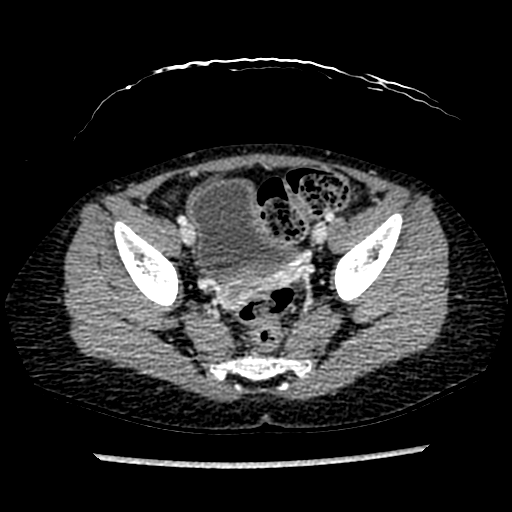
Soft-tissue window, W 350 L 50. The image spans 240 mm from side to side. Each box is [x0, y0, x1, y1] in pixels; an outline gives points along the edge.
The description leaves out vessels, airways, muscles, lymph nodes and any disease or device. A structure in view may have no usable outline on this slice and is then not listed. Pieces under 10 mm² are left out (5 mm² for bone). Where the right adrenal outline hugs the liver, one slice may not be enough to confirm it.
Transverse CT slice, female aged 5, with intravenous and oral contrast.
Structures:
[{"structure": "bladder", "location": ["outline 230,180 246,182 251,186 252,212 257,229 287,255 262,270 234,277 213,278 204,274 199,262 197,232 189,201 200,188"]},
{"structure": "uterus with cervix", "location": ["outline 292,260 298,261 302,266 299,276 294,282 286,285 270,284 259,287 237,302 228,306 225,306 220,302 218,296 218,283 247,278"]},
{"structure": "rectum", "location": ["outline 278,287 292,289 294,296 278,341 270,349 259,350 250,344 245,333 232,318 230,312 256,292"]},
{"structure": "large bowel", "location": ["outline 303,166 320,166 342,174 355,185 356,193 345,206 312,225 304,238 288,244 276,243 261,231 255,221 258,188 272,174"]},
{"structure": "bone", "location": ["outline 117,222 127,226 171,263 178,282 176,296 169,305 162,305 151,300 132,279 116,243 114,228", "outline 249,357 252,359 257,358 266,360 278,360 281,358 293,361 307,361 312,364 312,367 310,371 306,371 302,376 300,376 295,370 286,368 273,375 260,379 247,377 231,369 226,371 222,379 219,379 210,370 213,364 226,364 228,362", "outline 394,214 400,216 401,226 395,245 385,265 376,278 358,296 349,300 343,299 338,293 334,279 339,261"]},
{"structure": "body surface (skin)", "location": ["outline 252,143 297,144 346,154 413,176 442,195 483,241 507,291 501,325 481,370 466,381 402,411 352,425 323,429 261,427 218,431 171,427 112,413 58,395 39,385 18,349 6,310 6,298 30,254 63,214 88,191 114,178 195,150"]}]